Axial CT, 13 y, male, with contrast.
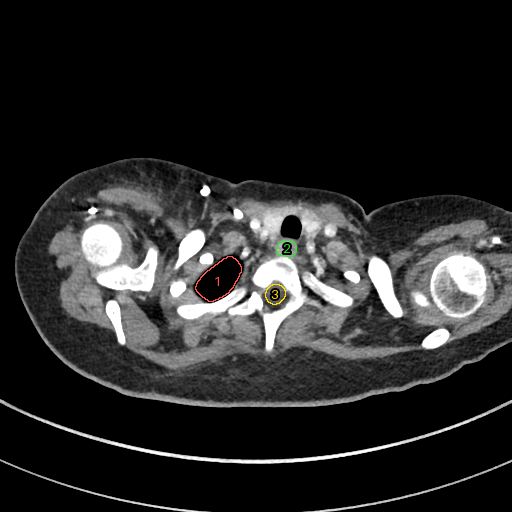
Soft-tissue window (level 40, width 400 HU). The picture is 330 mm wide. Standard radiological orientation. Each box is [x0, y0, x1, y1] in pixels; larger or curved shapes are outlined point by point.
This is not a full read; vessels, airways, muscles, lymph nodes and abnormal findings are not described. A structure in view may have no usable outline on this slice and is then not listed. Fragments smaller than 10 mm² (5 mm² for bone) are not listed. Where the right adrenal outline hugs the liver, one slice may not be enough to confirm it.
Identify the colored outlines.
1: right lung
2: esophagus
3: spinal canal
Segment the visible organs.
| Label | Position |
|---|---|
| Spinal canal | [265, 284, 285, 304] |
| Right lung | [195, 256, 241, 301] |
| Esophagus | [276, 240, 296, 256] |
| Skeleton | [82, 224, 121, 265]; outline 150,249 153,249 157,255 153,282 148,290 129,288 115,289 103,285 98,281 97,277 100,273 118,266 127,266 132,269 138,268 144,262; outline 112,300 115,301 119,307 121,327 124,336 123,342 119,341 114,326 106,313 106,305 108,302; [170, 282, 185, 296]; outline 196,230 200,231 203,235 202,246 198,251 184,262 180,265 177,265 180,243 188,234; outline 234,291 240,291 243,293 234,304 235,306 246,302 253,293 259,295 262,301 262,306 259,309 255,309 252,312 246,314 232,314 227,309 225,309 218,312 209,311 191,319 183,317 178,312 178,309 183,305 211,304 224,298; [200, 254, 212, 263]; outline 278,258 287,258 293,263 299,280 300,293 303,296 303,301 280,322 275,331 273,344 269,349 266,346 264,316 283,309 294,298 294,295 277,279 274,279 264,287 260,286 255,283 254,275 263,264; outline 310,276 312,276 322,284 348,296 351,299 351,302 345,306 333,303 325,297 324,293 320,289 317,287 313,287 306,282 306,279; [345, 271, 359, 282]; outline 373,258 381,260 389,270 393,293 401,309 401,314 399,316 393,315 386,308 369,275 368,268 370,261; [415, 294, 426, 305]; [423, 329, 448, 347]; outline 456,255 468,256 475,260 482,267 485,275 483,299 472,315 463,320 455,317 447,318 441,313 430,286 436,267 443,260 |
| Outer skin contour | outline 140,157 176,162 233,181 274,180 313,184 339,192 368,209 422,196 454,194 510,210 510,344 434,383 319,407 187,406 130,397 82,376 52,351 32,323 16,283 17,248 43,203 72,176 113,161 |